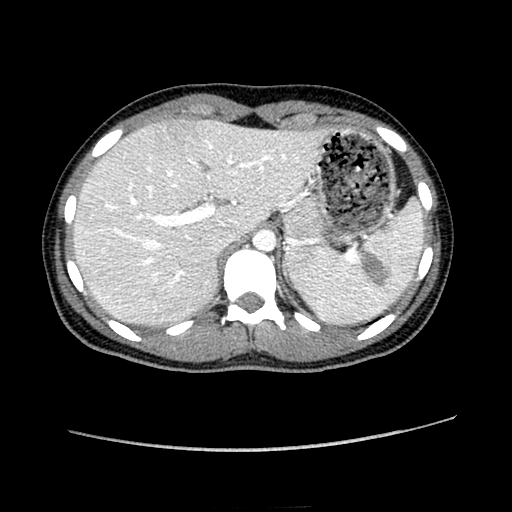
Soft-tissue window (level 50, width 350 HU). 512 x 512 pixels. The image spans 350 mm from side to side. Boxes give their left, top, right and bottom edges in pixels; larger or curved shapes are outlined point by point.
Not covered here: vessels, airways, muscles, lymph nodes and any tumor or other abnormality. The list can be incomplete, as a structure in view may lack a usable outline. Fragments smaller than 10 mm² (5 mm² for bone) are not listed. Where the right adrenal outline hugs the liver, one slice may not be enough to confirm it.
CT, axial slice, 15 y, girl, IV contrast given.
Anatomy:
[{"structure": "spinal canal", "location": ["left=239, top=292, right=261, bottom=310"]},
{"structure": "liver", "location": ["outline (168, 120) (206, 120) (274, 131) (334, 129) (319, 144) (313, 167) (298, 189) (277, 204) (265, 219) (218, 253) (217, 286) (204, 306) (165, 323) (129, 323) (105, 310) (82, 276) (73, 243) (76, 207) (88, 175) (110, 149) (136, 130)"]},
{"structure": "spleen", "location": ["outline (412, 197) (418, 200) (421, 209) (422, 239) (417, 263) (406, 285) (390, 304) (365, 319) (352, 323) (331, 323) (321, 319) (298, 293) (288, 271) (286, 251) (292, 247) (324, 245) (346, 258) (354, 258) (368, 236) (386, 225)"]},
{"structure": "stomach", "location": ["outline (342, 129) (362, 132) (382, 145) (393, 167) (394, 197) (378, 227) (343, 243) (330, 243) (321, 236) (324, 219) (316, 159) (328, 135)"]},
{"structure": "pancreas", "location": ["left=285, top=198, right=322, bottom=240"]},
{"structure": "left adrenal gland", "location": ["outline (283, 256) (286, 272) (294, 288) (294, 291) (289, 286) (284, 277) (282, 269)"]},
{"structure": "bones", "location": ["left=64, top=195, right=76, bottom=222", "outline (69, 261) (72, 261) (75, 264) (80, 273) (83, 282) (83, 289) (81, 291) (74, 285) (69, 276) (67, 270) (67, 263)", "outline (115, 130) (121, 131) (117, 141) (102, 154) (98, 156) (92, 155) (93, 149) (96, 144) (104, 136)", "outline (110, 320) (116, 321) (129, 328) (140, 339) (138, 341) (134, 341) (121, 336) (110, 327) (108, 323)", "outline (190, 320) (192, 322) (191, 325) (180, 334) (171, 335) (167, 333) (167, 329) (173, 325) (181, 323) (183, 321)", "outline (242, 249) (255, 250) (272, 259) (276, 281) (274, 300) (283, 316) (284, 329) (272, 319) (263, 319) (254, 324) (228, 319) (222, 322) (222, 319) (228, 314) (230, 305) (236, 305) (248, 313) (253, 313) (265, 303) (265, 300) (254, 291) (244, 292) (233, 301) (228, 297) (224, 287) (226, 263) (232, 254)", "outline (297, 312) (314, 321) (319, 326) (319, 329) (317, 331) (306, 329) (295, 318) (295, 314)", "outline (390, 314) (392, 314) (394, 318) (388, 326) (371, 337) (365, 339) (358, 339) (358, 336) (372, 324)", "outline (379, 127) (388, 129) (397, 134) (403, 140) (406, 148) (403, 151) (401, 151) (389, 144) (379, 134) (377, 130) (377, 128)", "left=418, top=182, right=432, bottom=209", "left=418, top=247, right=432, bottom=278"]},
{"structure": "skin surface", "location": ["outline (212, 82) (252, 86) (314, 84) (346, 90) (366, 98) (392, 115) (425, 151) (439, 175) (449, 204) (453, 250) (447, 279) (432, 314) (404, 345) (353, 365) (312, 373) (191, 373) (150, 367) (103, 353) (80, 341) (65, 326) (52, 299) (42, 255) (44, 219) (65, 167) (88, 137) (127, 104) (172, 86)"]}]